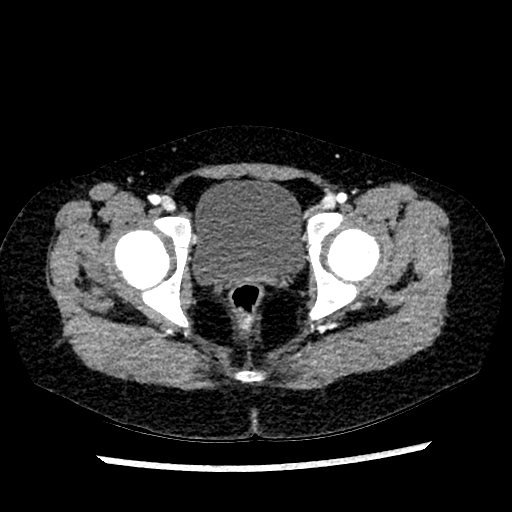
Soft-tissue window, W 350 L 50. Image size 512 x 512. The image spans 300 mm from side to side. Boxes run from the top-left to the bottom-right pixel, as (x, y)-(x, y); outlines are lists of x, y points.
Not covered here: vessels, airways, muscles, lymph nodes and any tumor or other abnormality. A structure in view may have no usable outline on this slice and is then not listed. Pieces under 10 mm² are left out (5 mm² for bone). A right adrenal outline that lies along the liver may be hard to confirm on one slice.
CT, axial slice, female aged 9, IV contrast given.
Outlined structures:
Right femoral head at (115, 230)-(169, 288). The urinary bladder is at outline (238, 180) (273, 183) (295, 197) (300, 210) (303, 265) (300, 270) (285, 275) (247, 275) (200, 285) (193, 273) (198, 239) (196, 207) (209, 188). The rectum is at (229, 282)-(261, 341). Uterus and cervix at (242, 277)-(277, 285). Left femoral head: (328, 230)-(378, 279). The other bones are at outline (164, 217) (183, 217) (188, 220) (190, 225) (190, 240) (186, 248) (186, 261) (179, 287) (180, 307) (187, 321) (186, 326) (174, 323) (145, 303) (142, 297) (145, 291) (157, 287) (162, 282) (168, 280) (175, 273) (177, 267) (173, 239) (154, 224) (157, 219); (237, 372)-(260, 381); outline (319, 213) (337, 213) (342, 217) (339, 225) (327, 233) (320, 242) (319, 263) (326, 272) (338, 280) (345, 284) (353, 285) (356, 289) (356, 294) (345, 305) (320, 318) (313, 319) (310, 313) (317, 299) (317, 283) (309, 255) (311, 244) (308, 240) (307, 226) (310, 218). The skin surface is at outline (233, 125) (291, 130) (381, 158) (454, 190) (474, 206) (499, 245) (503, 275) (493, 331) (481, 364) (469, 380) (402, 413) (345, 433) (295, 441) (252, 438) (207, 443) (162, 437) (118, 423) (51, 393) (33, 379) (18, 349) (1, 297) (1, 237) (19, 212) (50, 184) (196, 132).